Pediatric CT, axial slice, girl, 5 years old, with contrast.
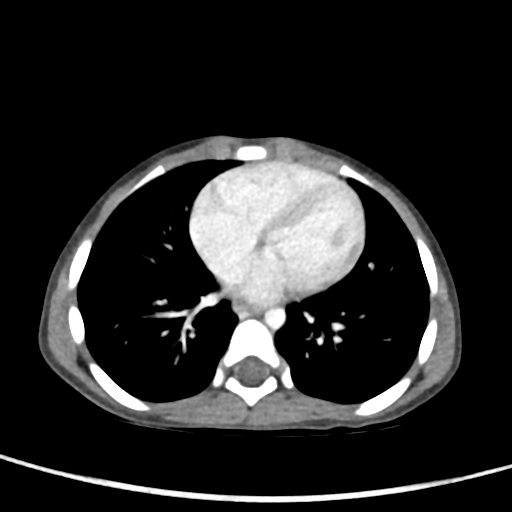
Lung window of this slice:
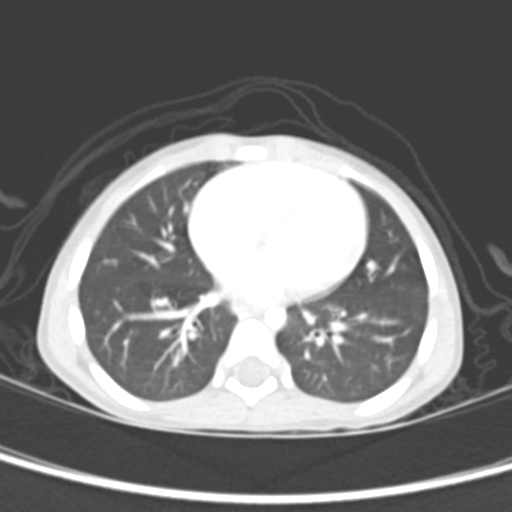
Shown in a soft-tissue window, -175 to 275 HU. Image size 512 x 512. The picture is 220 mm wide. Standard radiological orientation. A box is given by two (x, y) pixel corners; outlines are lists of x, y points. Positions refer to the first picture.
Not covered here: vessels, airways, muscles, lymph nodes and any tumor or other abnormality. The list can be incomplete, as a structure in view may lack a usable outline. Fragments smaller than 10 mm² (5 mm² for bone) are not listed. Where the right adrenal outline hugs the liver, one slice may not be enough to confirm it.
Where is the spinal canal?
Outline (248, 356) (256, 356) (260, 358) (267, 367) (267, 376) (265, 380) (259, 385) (248, 386) (241, 382) (238, 378) (237, 366) (242, 359).
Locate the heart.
Outline (272, 160) (311, 166) (345, 181) (361, 203) (365, 238) (353, 265) (334, 283) (295, 301) (263, 306) (230, 291) (216, 279) (192, 243) (189, 221) (196, 197) (211, 179) (238, 166).
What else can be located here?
Right lung: outline (207, 160) (230, 160) (233, 164) (208, 179) (183, 210) (187, 213) (189, 241) (215, 287) (188, 307) (175, 309) (166, 297) (157, 297) (151, 301) (152, 312) (129, 317) (142, 320) (182, 319) (179, 335) (169, 347) (171, 350) (176, 344) (181, 345) (173, 357) (173, 366) (188, 352) (188, 340) (193, 340) (198, 334) (194, 321) (198, 321) (197, 316) (205, 308) (226, 302) (237, 320) (227, 346) (215, 364) (211, 380) (200, 391) (178, 399) (151, 401) (120, 386) (88, 348) (86, 326) (78, 302) (78, 285) (98, 235) (125, 200) (177, 168)
Esophagus: (232, 297)-(264, 319)
Left lung: outline (353, 181) (377, 193) (407, 229) (427, 281) (429, 307) (417, 351) (405, 372) (372, 397) (342, 403) (309, 395) (297, 387) (290, 364) (276, 346) (276, 333) (285, 326) (288, 320) (286, 309) (291, 304) (301, 304) (326, 294) (352, 271) (364, 251) (366, 209) (360, 194) (351, 185) with a hole (303, 309) (316, 317) (313, 324) (301, 315) with a hole (335, 319) (347, 326) (340, 333) (344, 341) (338, 345) (337, 352) (331, 343) (333, 333) (329, 329) (329, 323) with a hole (320, 329) (326, 333) (322, 346) (303, 339) (312, 330) (317, 335)
Skeleton: outline (85, 240) (89, 240) (90, 242) (89, 252) (77, 282) (72, 288) (70, 288) (68, 286) (70, 267) (78, 248); (68, 306)-(83, 343); outline (91, 364) (94, 364) (100, 368) (115, 384) (148, 408) (144, 410) (137, 410) (121, 404) (114, 399) (98, 383) (94, 377) (90, 368); outline (158, 166) (161, 166) (164, 169) (162, 173) (150, 178) (139, 186) (133, 188); (214, 368)-(223, 385); outline (249, 319) (253, 319) (261, 323) (269, 332) (274, 351) (279, 360) (279, 364) (277, 366) (272, 366) (256, 355) (247, 355) (229, 366) (223, 362) (224, 357) (229, 350) (232, 336) (236, 328) (242, 322); outline (231, 377) (242, 386) (248, 388) (257, 388) (262, 385) (269, 377) (273, 377) (276, 381) (276, 387) (269, 393) (262, 396) (255, 403) (249, 405) (241, 396) (226, 387) (226, 382); (236, 146)-(266, 159); (282, 367)-(292, 387); outline (344, 165) (365, 178) (370, 184) (365, 183) (354, 177) (340, 173) (339, 171) (341, 167); outline (406, 378) (409, 379) (407, 387) (401, 395) (388, 406) (377, 412) (367, 415) (361, 415) (356, 413) (356, 411) (363, 403) (379, 395); (418, 239)-(437, 294); (419, 320)-(436, 363)
Outer skin contour: outline (211, 136) (289, 137) (332, 148) (372, 169) (414, 208) (443, 255) (459, 307) (459, 360) (451, 378) (435, 395) (399, 417) (359, 428) (182, 431) (148, 427) (120, 419) (88, 400) (53, 370) (40, 346) (40, 317) (50, 276) (73, 232) (106, 191) (137, 165) (172, 146)